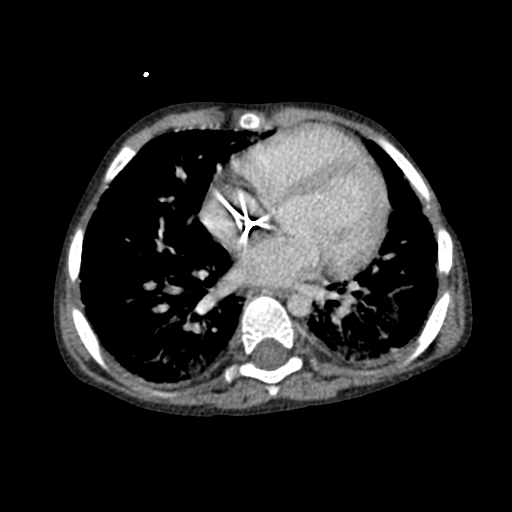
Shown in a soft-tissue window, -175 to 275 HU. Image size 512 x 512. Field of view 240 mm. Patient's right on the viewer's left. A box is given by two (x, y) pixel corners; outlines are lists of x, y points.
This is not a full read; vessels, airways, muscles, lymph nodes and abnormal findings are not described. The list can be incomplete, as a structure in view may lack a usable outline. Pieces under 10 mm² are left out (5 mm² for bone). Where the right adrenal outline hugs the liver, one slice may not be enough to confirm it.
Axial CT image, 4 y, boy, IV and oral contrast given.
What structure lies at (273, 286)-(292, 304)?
Esophagus.
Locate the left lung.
Outline (369, 142) (381, 149) (401, 171) (402, 179) (417, 199) (417, 212) (429, 225) (435, 243) (435, 296) (417, 330) (403, 344) (389, 345) (382, 357) (375, 354) (374, 348) (371, 356) (363, 361) (358, 355) (347, 358) (334, 351) (324, 343) (322, 335) (335, 330) (350, 333) (358, 321) (366, 321) (360, 335) (376, 334) (379, 340) (376, 346) (383, 347) (394, 326) (405, 317) (400, 299) (414, 287) (412, 283) (396, 284) (386, 288) (384, 293) (378, 293) (379, 289) (371, 282) (382, 267) (395, 262) (398, 254) (391, 247) (387, 250) (383, 247) (390, 231) (390, 216) (395, 209) (390, 201) (384, 171) (368, 148); (335, 296)-(347, 310); (359, 294)-(371, 303).
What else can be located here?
Right lung: outline (190, 130) (239, 133) (239, 141) (244, 145) (227, 154) (223, 161) (213, 161) (213, 170) (210, 178) (204, 181) (207, 188) (198, 209) (189, 211) (180, 222) (186, 228) (197, 221) (209, 239) (225, 251) (229, 264) (220, 269) (210, 261) (194, 265) (187, 271) (185, 274) (197, 281) (196, 287) (204, 292) (192, 306) (180, 303) (170, 315) (166, 315) (172, 308) (170, 297) (185, 300) (195, 292) (173, 281) (182, 279) (183, 275) (169, 271) (160, 280) (146, 279) (139, 287) (143, 294) (123, 297) (120, 308) (125, 310) (131, 304) (150, 305) (142, 317) (151, 322) (154, 336) (165, 322) (177, 322) (185, 330) (199, 333) (204, 317) (229, 298) (237, 299) (240, 309) (218, 359) (189, 379) (156, 382) (148, 379) (144, 372) (138, 373) (124, 357) (118, 355) (116, 349) (109, 349) (102, 341) (96, 329) (101, 318) (94, 320) (90, 317) (88, 305) (82, 298) (82, 253) (88, 225) (102, 196) (112, 187) (116, 177) (152, 140) with a hole (182, 154) (188, 173) (187, 189) (173, 175) (172, 165) (179, 162) with a hole (171, 193) (176, 196) (177, 208) (173, 212) (155, 199) with a hole (160, 214) (166, 219) (164, 239) (184, 254) (182, 259) (167, 251) (163, 255) (153, 251) (152, 238); (205, 277)-(215, 285)
Heart: outline (310, 122) (337, 124) (351, 130) (379, 169) (388, 198) (385, 229) (371, 260) (350, 277) (326, 285) (282, 280) (257, 273) (231, 255) (199, 217) (200, 208) (216, 179) (234, 159) (278, 130)
Vertebral canal: (252, 338)-(286, 369)
Bone: (68, 230)-(82, 279); outline (75, 309) (81, 313) (94, 335) (98, 345) (99, 355) (103, 364) (96, 360) (82, 341) (74, 323) (72, 313); (106, 147)-(134, 179); (240, 114)-(259, 127); outline (292, 358) (297, 358) (301, 361) (300, 367) (286, 374) (281, 379) (273, 383) (264, 381) (250, 375) (244, 375) (240, 372) (240, 368) (246, 364) (251, 364) (254, 367) (261, 370) (273, 371) (285, 365); (242, 296)-(292, 353); (266, 385)-(279, 396); outline (381, 141) (386, 142) (392, 146) (413, 167) (428, 191) (429, 195) (427, 199) (411, 182) (403, 170) (385, 149); outline (446, 293) (449, 296) (449, 301) (439, 330) (423, 350) (412, 357) (420, 344) (419, 339) (436, 304); (438, 230)-(452, 272)
Body surface (skin): outline (202, 101) (320, 102) (357, 112) (382, 127) (423, 176) (460, 244) (471, 295) (471, 328) (463, 346) (430, 369) (373, 393) (334, 403) (257, 415) (191, 416) (153, 411) (110, 395) (77, 377) (58, 347) (53, 304) (62, 249) (78, 206) (105, 155) (131, 126) (161, 108)